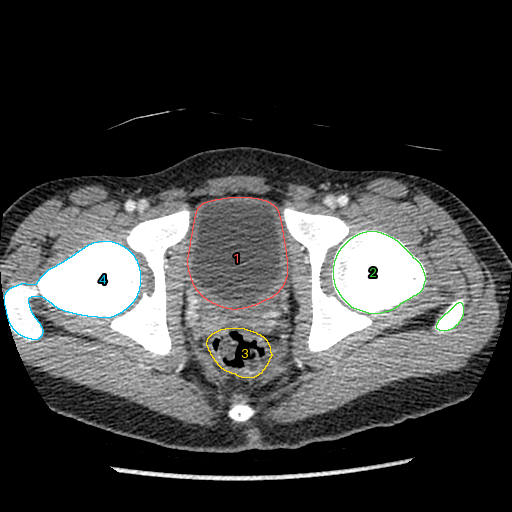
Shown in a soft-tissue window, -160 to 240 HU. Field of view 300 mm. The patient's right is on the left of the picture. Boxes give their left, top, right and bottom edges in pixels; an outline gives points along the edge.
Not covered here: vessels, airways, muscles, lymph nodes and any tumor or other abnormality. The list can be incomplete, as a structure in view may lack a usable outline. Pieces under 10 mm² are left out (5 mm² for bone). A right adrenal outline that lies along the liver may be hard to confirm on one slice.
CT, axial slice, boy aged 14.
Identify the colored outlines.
1: urinary bladder
2: left proximal femur
3: rectum
4: right proximal femur
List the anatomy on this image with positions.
The right proximal femur is at outline (98, 241) (118, 243) (134, 255) (140, 270) (140, 286) (134, 301) (114, 316) (97, 317) (64, 311) (41, 296) (32, 296) (28, 299) (29, 306) (42, 327) (42, 335) (31, 339) (18, 334) (7, 318) (5, 292) (21, 283) (35, 284) (48, 269). Urinary bladder: outline (228, 197) (258, 198) (277, 208) (287, 257) (287, 276) (279, 291) (255, 305) (237, 309) (222, 307) (204, 298) (194, 287) (187, 266) (197, 208) (204, 202). Rectum: outline (225, 328) (244, 328) (260, 334) (267, 340) (272, 355) (261, 373) (254, 377) (241, 377) (224, 370) (217, 364) (208, 350) (206, 341) (212, 333). Left proximal femur at outline (366, 231) (381, 232) (397, 240) (420, 263) (425, 275) (419, 293) (381, 313) (368, 313) (351, 307) (339, 294) (333, 279) (334, 260) (340, 248) (353, 236); outline (458, 302) (461, 302) (463, 305) (463, 315) (458, 324) (453, 328) (444, 331) (437, 329) (436, 324) (438, 320). The other bones are at outline (183, 210) (188, 212) (187, 230) (184, 236) (167, 247) (163, 254) (166, 325) (171, 345) (166, 354) (153, 355) (135, 340) (112, 330) (111, 327) (111, 322) (132, 310) (144, 294) (150, 297) (155, 287) (154, 273) (146, 257) (129, 245) (127, 237) (142, 222); left=229, top=405, right=252, bottom=420; outline (288, 208) (297, 212) (332, 216) (348, 227) (348, 233) (325, 253) (319, 272) (319, 286) (328, 297) (334, 297) (349, 310) (371, 320) (367, 327) (348, 334) (321, 351) (312, 351) (307, 342) (313, 317) (312, 269) (308, 249) (290, 233) (286, 224) (284, 212). The skin surface is at outline (234, 147) (271, 150) (338, 170) (385, 170) (419, 176) (447, 189) (482, 222) (510, 255) (510, 298) (484, 370) (463, 400) (423, 417) (334, 441) (296, 449) (232, 454) (167, 449) (81, 423) (58, 413) (47, 403) (23, 362) (1, 301) (1, 216) (20, 196) (45, 182) (76, 176) (149, 174) (200, 152).